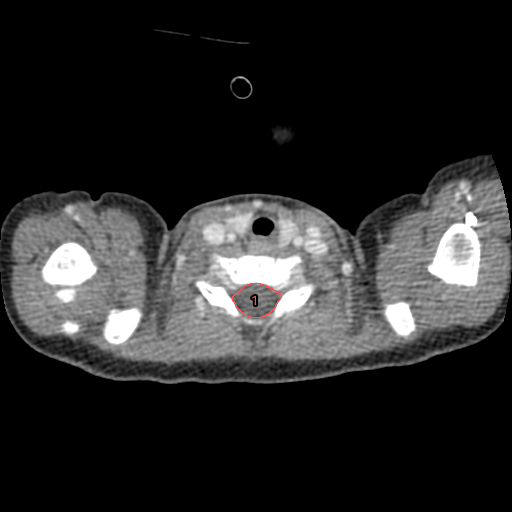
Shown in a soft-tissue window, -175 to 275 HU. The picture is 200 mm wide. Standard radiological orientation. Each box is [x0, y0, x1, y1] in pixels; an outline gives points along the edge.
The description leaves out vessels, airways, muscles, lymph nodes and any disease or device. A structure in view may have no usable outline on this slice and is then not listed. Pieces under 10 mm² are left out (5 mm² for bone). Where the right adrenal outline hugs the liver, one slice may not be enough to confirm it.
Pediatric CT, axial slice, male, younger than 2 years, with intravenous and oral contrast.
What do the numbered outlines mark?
1: vertebral canal
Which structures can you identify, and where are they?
| Structure | Location |
|---|---|
| Vertebral canal | [232, 283, 281, 317] |
| Esophagus | [249, 238, 275, 254] |
| Bone | [42, 242, 96, 285]; [56, 288, 75, 302]; [63, 322, 78, 333]; [104, 308, 140, 344]; outline 199,281 207,282 212,286 222,287 233,302 238,315 233,316 228,313 224,308 212,305 203,295 196,284; [213, 254, 301, 289]; outline 302,285 311,285 312,287 311,292 305,302 292,312 284,312 278,317 274,317 276,306 282,296 286,292 294,288 298,288; [385, 302, 414, 335]; outline 468,212 471,212 477,220 478,225 470,227 476,233 480,244 477,280 473,286 447,283 428,269 443,235 452,225 457,223 463,224 465,215 |
| Body surface (skin) | outline 469,157 482,158 491,164 510,202 507,211 511,272 506,303 510,303 510,307 498,325 480,341 425,361 284,383 114,380 87,373 40,353 19,335 1,307 5,303 0,272 1,217 33,194 46,191 123,193 135,196 167,215 178,215 227,196 280,192 299,198 338,220 353,222 384,202 418,189 445,166 |